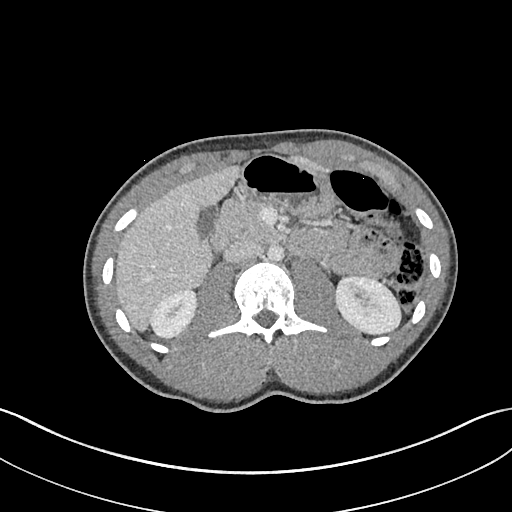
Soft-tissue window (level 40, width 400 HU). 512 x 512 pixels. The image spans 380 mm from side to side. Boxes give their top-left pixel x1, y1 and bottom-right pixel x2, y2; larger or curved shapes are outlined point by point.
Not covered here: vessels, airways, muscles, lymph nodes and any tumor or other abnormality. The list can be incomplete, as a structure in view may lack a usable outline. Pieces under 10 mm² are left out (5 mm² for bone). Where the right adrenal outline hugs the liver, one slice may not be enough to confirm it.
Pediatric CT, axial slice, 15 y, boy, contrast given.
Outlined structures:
- Liver: outline [234, 166, 238, 171, 227, 192, 217, 201, 200, 205, 193, 217, 195, 241, 207, 243, 210, 249, 211, 263, 207, 272, 195, 287, 177, 289, 163, 296, 152, 308, 147, 325, 142, 330, 137, 329, 125, 313, 116, 287, 118, 252, 126, 232, 149, 205, 170, 190]; outline [289, 155, 297, 155, 308, 158, 325, 169, 326, 171, 321, 171, 307, 167, 292, 160, 288, 157]; 54.1 cm²
- Right kidney: x1=151 y1=290 x2=196 y2=339; 9.1 cm²
- Gallbladder: x1=194 y1=202 x2=218 y2=241; 4.0 cm²
- Duodenum: outline [238, 184, 246, 195, 233, 213, 230, 221, 233, 226, 240, 229, 275, 228, 285, 234, 303, 228, 320, 228, 325, 233, 327, 240, 324, 256, 320, 260, 313, 260, 279, 244, 248, 239, 229, 243, 221, 253, 216, 253, 211, 245, 211, 237, 217, 225, 222, 204, 230, 197]; 16.0 cm²
- Pancreas: x1=232 y1=198 x2=267 y2=227; 4.0 cm²
- Stomach: outline [263, 153, 282, 156, 320, 174, 329, 192, 329, 210, 320, 216, 298, 215, 276, 207, 246, 189, 241, 180, 241, 168, 247, 160]; 21.8 cm²
- Spinal canal: x1=256 y1=310 x2=275 y2=327
- Small intestine: outline [334, 224, 343, 224, 351, 228, 364, 225, 389, 237, 395, 245, 395, 262, 389, 272, 381, 278, 376, 278, 363, 274, 339, 273, 329, 269, 323, 262, 328, 250, 328, 236, 324, 227]; 17.5 cm²
- Large intestine: outline [334, 168, 353, 169, 368, 174, 401, 203, 404, 233, 421, 247, 425, 259, 423, 283, 409, 316, 404, 313, 391, 289, 397, 260, 396, 242, 385, 232, 357, 219, 338, 201, 328, 179, 329, 172]; 28.2 cm²
- Left kidney: outline [347, 276, 371, 278, 384, 285, 391, 292, 401, 312, 401, 319, 396, 328, 383, 334, 371, 334, 358, 329, 342, 316, 335, 302, 335, 293, 340, 280]; 16.3 cm²
- Bones: x1=102 y1=258 x2=113 y2=283; outline [131, 209, 136, 212, 135, 217, 124, 228, 117, 230, 115, 228, 115, 225, 119, 219]; outline [118, 309, 121, 310, 126, 317, 130, 327, 129, 331, 124, 330, 117, 322, 116, 311]; x1=151 y1=343 x2=167 y2=352; outline [266, 262, 282, 269, 289, 278, 294, 292, 295, 314, 302, 320, 326, 330, 306, 329, 296, 334, 285, 334, 278, 328, 272, 333, 269, 342, 260, 332, 248, 335, 234, 331, 211, 337, 209, 335, 211, 332, 233, 325, 240, 320, 241, 311, 234, 295, 239, 277, 252, 266] with a hole [266, 296, 268, 308, 279, 315, 269, 329, 260, 326, 251, 317, 262, 308, 261, 302]; x1=371 y1=336 x2=389 y2=345; x1=412 y1=301 x2=425 y2=323; outline [418, 209, 422, 210, 431, 220, 432, 226, 430, 228, 426, 227, 419, 220, 416, 214, 416, 210]; x1=429 y1=254 x2=440 y2=277
- Skin surface: outline [309, 128, 345, 132, 384, 148, 410, 167, 434, 194, 449, 220, 457, 250, 455, 287, 440, 324, 397, 375, 379, 389, 352, 401, 310, 403, 272, 395, 242, 409, 216, 412, 148, 389, 110, 354, 96, 333, 86, 307, 84, 258, 90, 234, 100, 214, 137, 170, 175, 146, 214, 136]